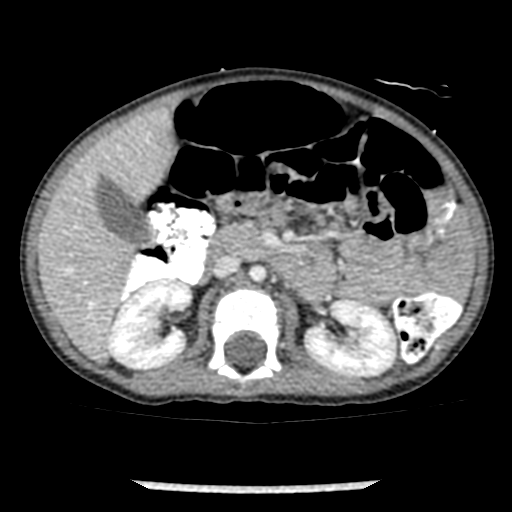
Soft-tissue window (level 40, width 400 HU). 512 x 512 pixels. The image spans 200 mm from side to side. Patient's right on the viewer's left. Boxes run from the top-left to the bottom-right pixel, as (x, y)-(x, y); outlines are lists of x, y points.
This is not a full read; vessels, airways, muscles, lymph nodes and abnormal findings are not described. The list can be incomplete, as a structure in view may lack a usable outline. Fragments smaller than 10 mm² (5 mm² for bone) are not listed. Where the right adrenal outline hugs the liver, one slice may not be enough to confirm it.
CT, axial slice, male, younger than 2 years, IV and oral contrast given.
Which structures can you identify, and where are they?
Spinal canal at outline (239, 336) (251, 336) (259, 341) (262, 351) (260, 358) (255, 363) (245, 366) (238, 365) (233, 362) (229, 357) (228, 348) (230, 343). Liver: outline (176, 100) (170, 115) (173, 150) (157, 185) (145, 198) (138, 200) (117, 176) (105, 169) (95, 170) (90, 179) (89, 195) (99, 226) (109, 237) (133, 250) (125, 283) (107, 330) (107, 359) (100, 363) (87, 356) (71, 340) (44, 295) (38, 263) (42, 223) (60, 183) (84, 154) (125, 122). Gallbladder: outline (100, 171) (117, 179) (141, 208) (151, 226) (151, 238) (148, 242) (138, 246) (128, 245) (113, 237) (102, 226) (92, 198) (94, 175). Pancreas at (236, 222)-(257, 234). Duodenum: outline (223, 228) (255, 237) (278, 250) (290, 254) (295, 261) (293, 267) (287, 272) (281, 272) (262, 260) (226, 253) (218, 256) (214, 260) (209, 278) (205, 282) (202, 282) (201, 279) (206, 265) (208, 247) (216, 233). Small intestine: outline (361, 116) (383, 118) (417, 137) (441, 165) (464, 203) (471, 221) (475, 248) (473, 280) (465, 302) (433, 288) (412, 294) (399, 293) (385, 306) (328, 293) (318, 301) (311, 301) (297, 293) (289, 282) (289, 276) (298, 267) (299, 250) (318, 242) (327, 246) (332, 257) (337, 259) (337, 246) (358, 233) (362, 224) (360, 219) (334, 207) (322, 207) (302, 215) (297, 201) (289, 196) (284, 200) (289, 221) (280, 226) (268, 226) (255, 216) (225, 213) (208, 199) (180, 191) (167, 179) (176, 151) (183, 144) (235, 158) (274, 154) (339, 136). Large intestine at outline (161, 183) (181, 194) (207, 202) (213, 208) (217, 226) (207, 242) (201, 275) (195, 284) (172, 276) (158, 277) (137, 287) (121, 301) (135, 253) (154, 239) (154, 225) (144, 206); outline (258, 79) (291, 80) (326, 92) (343, 106) (346, 116) (344, 129) (298, 147) (249, 156) (191, 143) (176, 134) (173, 114) (182, 100) (215, 84); outline (427, 291) (452, 297) (462, 305) (462, 310) (458, 319) (436, 339) (428, 352) (417, 362) (409, 364) (403, 361) (400, 354) (400, 339) (392, 318) (391, 304) (398, 297) (415, 296). Right kidney: outline (162, 279) (186, 284) (191, 290) (192, 299) (182, 308) (166, 304) (161, 306) (156, 313) (159, 324) (154, 332) (163, 339) (173, 330) (179, 330) (185, 335) (185, 345) (174, 359) (159, 367) (135, 369) (123, 365) (107, 349) (116, 314) (133, 293). Left kidney: outline (340, 299) (366, 304) (379, 311) (390, 323) (396, 337) (396, 353) (393, 363) (384, 372) (366, 377) (347, 376) (324, 367) (307, 353) (303, 343) (304, 333) (315, 325) (321, 326) (328, 337) (338, 343) (354, 345) (357, 342) (357, 331) (344, 325) (330, 311) (330, 304). The skeleton is at outline (240, 289) (253, 290) (268, 296) (276, 309) (275, 324) (278, 334) (274, 353) (280, 368) (277, 371) (272, 369) (271, 376) (242, 381) (220, 374) (216, 368) (209, 366) (215, 352) (213, 326) (218, 304) (223, 297) with a hole (240, 329) (256, 331) (268, 345) (264, 365) (243, 378) (224, 363) (223, 357) (223, 343) (232, 333). Outer skin contour at outline (244, 72) (332, 80) (373, 92) (411, 116) (436, 137) (457, 158) (475, 184) (485, 205) (493, 237) (493, 276) (489, 297) (483, 315) (464, 347) (439, 374) (421, 387) (389, 401) (347, 407) (258, 403) (143, 405) (114, 395) (76, 374) (55, 355) (40, 334) (24, 296) (19, 250) (30, 201) (55, 158) (92, 123) (144, 94) (193, 78).